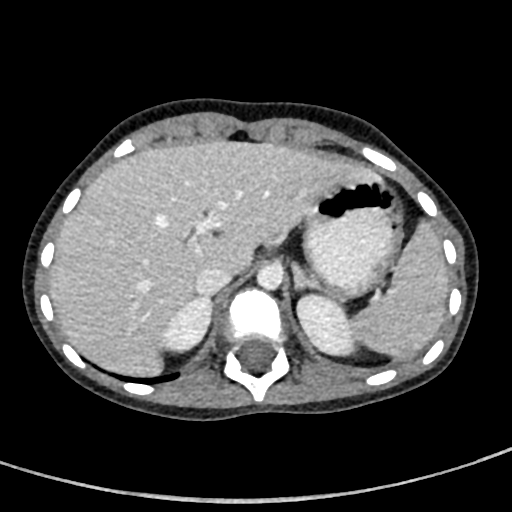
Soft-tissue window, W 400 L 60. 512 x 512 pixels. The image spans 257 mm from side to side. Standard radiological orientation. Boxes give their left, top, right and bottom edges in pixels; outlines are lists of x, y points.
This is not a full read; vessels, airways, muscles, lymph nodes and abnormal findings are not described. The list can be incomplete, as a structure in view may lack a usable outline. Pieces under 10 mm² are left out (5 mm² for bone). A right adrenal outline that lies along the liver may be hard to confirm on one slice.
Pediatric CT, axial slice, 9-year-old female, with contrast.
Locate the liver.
Outline (201, 142) (282, 146) (355, 164) (375, 174) (342, 183) (326, 192) (293, 225) (263, 239) (243, 270) (234, 273) (219, 267) (207, 267) (199, 271) (194, 280) (195, 295) (179, 306) (163, 325) (162, 369) (159, 373) (142, 377) (104, 369) (67, 340) (54, 314) (50, 269) (60, 231) (85, 191) (114, 163) (141, 151).
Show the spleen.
Outline (422, 218) (433, 228) (443, 253) (447, 282) (443, 316) (433, 337) (416, 353) (405, 356) (382, 353) (360, 344) (352, 336) (351, 324) (359, 311) (377, 303) (388, 293) (400, 257).
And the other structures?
Spinal canal: left=239, top=339, right=275, bottom=371
Stomach: outline (374, 176) (388, 182) (402, 200) (401, 245) (391, 269) (377, 287) (362, 295) (346, 295) (323, 284) (312, 272) (302, 252) (300, 227) (306, 213) (326, 194) (342, 185)
Left adrenal gland: outline (294, 258) (300, 263) (315, 281) (329, 290) (341, 294) (346, 298) (346, 301) (342, 302) (324, 291) (316, 288) (295, 289) (291, 269) (291, 261)
Right kidney: left=164, top=296, right=211, bottom=352
Left kidney: outline (306, 294) (317, 294) (329, 298) (343, 308) (350, 325) (354, 345) (352, 353) (348, 355) (332, 355) (316, 347) (310, 340) (297, 312) (297, 303)
Skeleton: left=40, top=295, right=52, bottom=320; left=41, top=242, right=54, bottom=266; left=63, top=189, right=80, bottom=213; left=63, top=344, right=84, bottom=367; left=114, top=139, right=134, bottom=157; left=124, top=383, right=153, bottom=394; outline (280, 348) (283, 349) (288, 363) (287, 371) (268, 386) (263, 398) (260, 401) (257, 401) (254, 398) (253, 394) (242, 383) (232, 379) (224, 371) (227, 356) (231, 352) (239, 362) (240, 370) (242, 372) (249, 374) (255, 378) (260, 378) (272, 369) (272, 362) (278, 354) (277, 349); left=230, top=292, right=280, bottom=341; left=363, top=148, right=396, bottom=170; left=367, top=370, right=395, bottom=385; left=417, top=192, right=436, bottom=215; left=423, top=340, right=443, bottom=364; left=443, top=240, right=456, bottom=263; left=449, top=289, right=460, bottom=314
Outer skin contour: outline (192, 98) (296, 102) (351, 114) (386, 135) (442, 188) (473, 236) (478, 280) (475, 304) (463, 340) (452, 360) (439, 374) (395, 397) (343, 411) (257, 413) (193, 421) (144, 413) (114, 403) (81, 386) (59, 367) (32, 327) (24, 303) (22, 273) (32, 230) (63, 180) (116, 125) (152, 106)